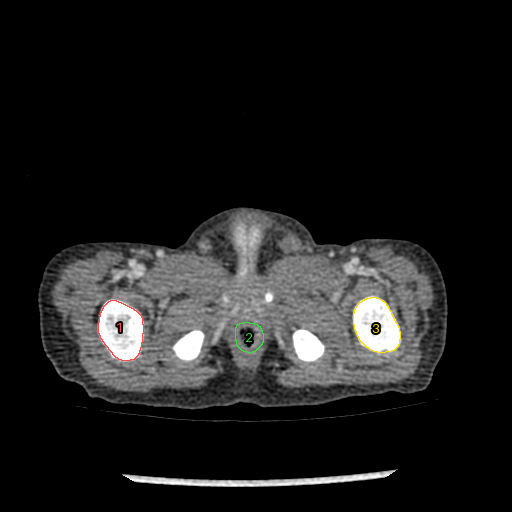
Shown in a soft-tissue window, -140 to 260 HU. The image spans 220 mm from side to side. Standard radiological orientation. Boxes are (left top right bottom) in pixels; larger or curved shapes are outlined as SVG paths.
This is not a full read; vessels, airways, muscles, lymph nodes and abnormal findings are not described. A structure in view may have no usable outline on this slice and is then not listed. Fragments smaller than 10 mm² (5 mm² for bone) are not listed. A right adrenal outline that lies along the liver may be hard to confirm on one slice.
Transverse CT slice, male, 2 years old, with intravenous and oral contrast.
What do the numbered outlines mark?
1: right proximal femur
2: rectum
3: left proximal femur
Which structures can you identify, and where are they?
- Right proximal femur: (98 300 143 360); 4.0 cm²
- Rectum: (235 322 263 352); 1.4 cm²
- Left proximal femur: (353 297 400 352); 3.8 cm²
- Other bones: (173 330 203 360); (265 292 273 302); (293 329 324 361)
- Skin surface: outline M234 208H259L282 214L325 242L391 238L410 242L426 251L441 273L447 298L445 343L430 379L411 393L357 397L309 407L274 409L235 405L188 411L103 401L89 395L56 370L42 343L38 292L48 263L59 252L88 242L174 244L209 218Z